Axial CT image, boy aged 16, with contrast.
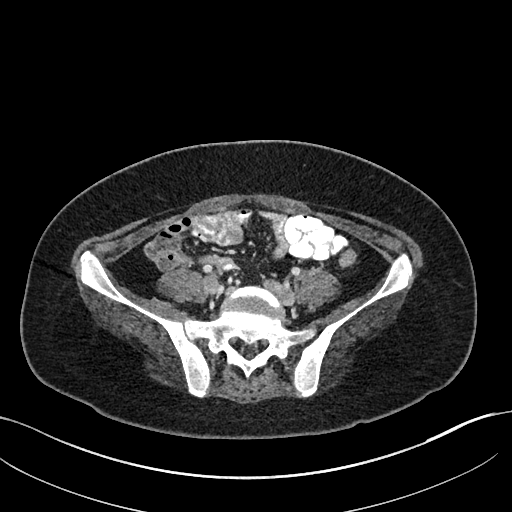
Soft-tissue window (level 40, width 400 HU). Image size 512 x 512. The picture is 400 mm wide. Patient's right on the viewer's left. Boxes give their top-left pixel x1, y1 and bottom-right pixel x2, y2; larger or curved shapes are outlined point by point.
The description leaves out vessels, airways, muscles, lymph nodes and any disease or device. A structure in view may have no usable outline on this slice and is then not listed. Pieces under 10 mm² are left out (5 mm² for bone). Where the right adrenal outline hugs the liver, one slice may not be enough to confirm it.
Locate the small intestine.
Outline [246, 208, 252, 213, 248, 221, 241, 225, 242, 241, 237, 244, 221, 246, 193, 236, 188, 229, 181, 232, 182, 251, 188, 256, 207, 254, 228, 256, 239, 267, 238, 269, 224, 271, 214, 264, 198, 264, 189, 260, 163, 272, 143, 252, 145, 244, 152, 241, 161, 229, 183, 216]; outline [258, 210, 291, 216, 299, 214, 313, 216, 331, 226, 335, 234, 342, 234, 349, 244, 324, 260, 286, 253, 281, 260, 275, 261, 269, 257, 269, 254, 277, 246, 272, 222, 260, 217, 257, 213].
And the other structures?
- Large intestine: x1=339 y1=248 x2=356 y2=267
- Bones: outline [87, 251, 97, 259, 111, 284, 123, 297, 161, 318, 183, 325, 189, 320, 217, 320, 225, 311, 246, 312, 278, 319, 281, 326, 290, 332, 311, 330, 313, 335, 290, 344, 282, 358, 271, 355, 247, 376, 241, 367, 228, 362, 223, 350, 213, 352, 208, 345, 208, 337, 190, 338, 184, 326, 184, 335, 200, 351, 209, 371, 205, 393, 196, 395, 190, 391, 180, 355, 168, 331, 152, 317, 82, 281, 80, 258] with a hole [232, 336, 239, 336, 250, 345, 256, 339, 265, 338, 269, 345, 248, 361, 228, 344]; outline [245, 287, 255, 287, 268, 291, 277, 300, 279, 305, 277, 307, 274, 307, 263, 298, 256, 295, 238, 296, 233, 298, 231, 297, 231, 295, 237, 289]; outline [402, 255, 407, 257, 411, 266, 411, 274, 408, 277, 407, 284, 363, 306, 335, 329, 321, 359, 315, 390, 309, 395, 302, 395, 302, 392, 296, 387, 295, 383, 295, 369, 301, 359, 302, 352, 318, 338, 327, 326, 337, 322, 371, 299, 383, 286, 394, 262]
- Skin surface: outline [242, 140, 308, 142, 358, 156, 406, 180, 445, 213, 471, 261, 477, 318, 469, 354, 459, 372, 444, 387, 394, 415, 336, 433, 275, 439, 190, 439, 113, 421, 49, 387, 34, 374, 22, 347, 20, 314, 34, 251, 54, 217, 81, 192, 131, 164, 187, 146]